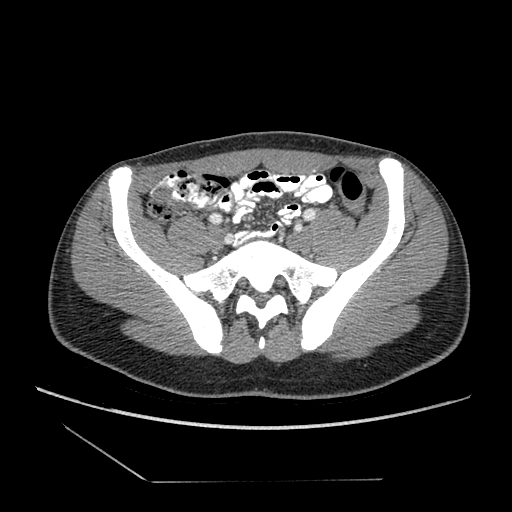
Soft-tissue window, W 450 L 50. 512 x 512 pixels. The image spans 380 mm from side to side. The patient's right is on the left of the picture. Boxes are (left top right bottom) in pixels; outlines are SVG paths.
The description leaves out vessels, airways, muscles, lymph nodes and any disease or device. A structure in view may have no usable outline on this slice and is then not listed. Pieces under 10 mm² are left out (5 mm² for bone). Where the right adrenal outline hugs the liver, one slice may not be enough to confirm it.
CT, axial slice, male, 15 years old, IV and oral contrast given.
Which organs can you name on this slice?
Large intestine and small intestine.
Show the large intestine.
Outline M179 168L210 175H224L231 180L221 191L216 201L207 209L165 220L159 219L153 216L148 209V194L155 183Z; outline M334 165H343L349 171H352L362 183L365 189L363 208L358 214L351 213L345 207L340 199L337 188L328 181L327 172Z.
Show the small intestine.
Outline M255 169L284 174L324 173L327 183L333 188V194L324 203L307 206L294 220L282 241L262 237L235 246L232 240L238 231L266 229L274 220L275 214L294 199L289 193L277 199H260L243 220L234 223L224 211L216 207V202L237 177Z.
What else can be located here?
- Bones: outline M386 158L398 161L403 169L402 235L393 251L344 306L330 336L311 350L301 346L302 320L308 308L330 286L312 285L304 303L292 293L287 280L279 273L265 291L256 289L245 276H241L221 301L215 299L209 289L195 292L214 309L221 325L222 348L211 353L196 342L179 308L123 250L113 230L108 180L114 170L127 167L131 171L128 217L135 242L154 263L181 281L184 276L206 270L224 256L256 241L272 243L312 263L332 267L338 278L346 270L365 261L385 235L389 197L379 163Z; outline M242 295H246L251 298L255 302V305L260 309L263 308L266 303L275 295H280L285 301L287 312H280L273 316L261 328L258 325L257 318L253 314L247 311H241L238 313L236 312L237 302L240 296Z; (259 337 264 348)
- Skin surface: outline M271 131L319 134L388 150L411 162L433 183L455 218L469 269L467 324L452 352L423 371L367 393L334 399H279L255 395H177L131 379L65 348L50 326L49 278L62 231L88 187L105 170L123 160L200 140Z